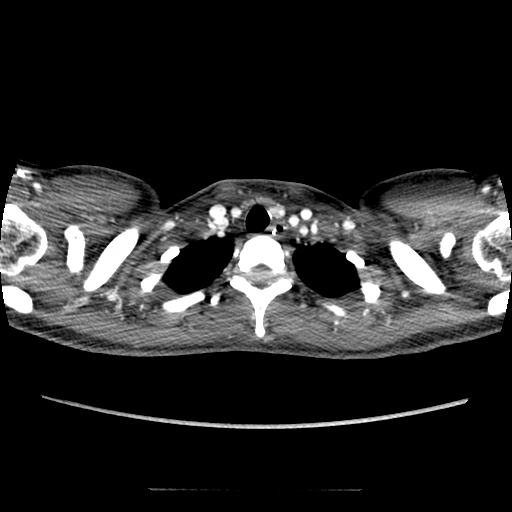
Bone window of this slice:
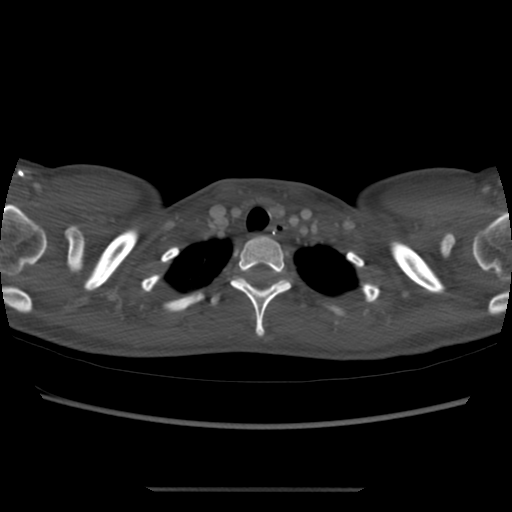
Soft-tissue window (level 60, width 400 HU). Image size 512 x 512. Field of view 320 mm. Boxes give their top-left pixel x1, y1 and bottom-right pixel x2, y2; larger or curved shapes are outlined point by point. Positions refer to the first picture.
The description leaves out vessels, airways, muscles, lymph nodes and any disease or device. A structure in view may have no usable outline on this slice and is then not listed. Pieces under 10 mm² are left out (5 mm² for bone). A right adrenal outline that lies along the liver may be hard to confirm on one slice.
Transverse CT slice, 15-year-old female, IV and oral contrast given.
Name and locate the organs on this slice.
| Structure | Location |
|---|---|
| Spinal canal | x1=249 y1=263 x2=272 y2=287 |
| Right lung | outline [238, 228, 243, 236, 236, 242, 231, 261, 214, 284, 181, 295, 169, 291, 164, 286, 162, 282, 164, 271, 189, 240, 212, 235, 223, 236] |
| Left lung | x1=294 y1=244 x2=357 y2=295 |
| Esophagus | x1=266 y1=220 x2=289 y2=237 |
| Skeleton | x1=0 y1=204 x2=47 y2=275; x1=3 y1=286 x2=31 y2=312; x1=65 y1=226 x2=84 y2=271; outline [132, 228, 137, 231, 137, 239, 131, 251, 104, 283, 90, 291, 86, 290, 84, 283, 103, 251, 117, 236]; x1=141 y1=274 x2=159 y2=291; x1=161 y1=246 x2=178 y2=263; outline [197, 292, 201, 293, 203, 297, 182, 311, 168, 311, 164, 307, 164, 305, 171, 300, 175, 300]; x1=212 y1=296 x2=217 y2=304; outline [256, 236, 268, 236, 280, 246, 283, 251, 284, 264, 282, 276, 291, 281, 291, 286, 274, 297, 268, 304, 263, 315, 264, 332, 261, 336, 256, 333, 254, 308, 249, 298, 230, 283, 234, 276, 241, 276, 254, 287, 263, 289, 282, 276, 272, 274, 271, 269, 264, 263, 253, 266, 249, 273, 240, 270, 238, 266, 239, 257, 236, 251, 241, 250, 246, 242]; x1=330 y1=306 x2=343 y2=315; x1=346 y1=251 x2=363 y2=267; x1=362 y1=282 x2=379 y2=303; outline [393, 241, 398, 241, 409, 246, 428, 265, 444, 287, 441, 293, 431, 293, 426, 291, 403, 272, 392, 255, 390, 245]; x1=440 y1=233 x2=455 y2=256; x1=472 y1=212 x2=511 y2=281; x1=488 y1=292 x2=507 y2=314 |
| Outer skin contour | outline [24, 163, 50, 168, 78, 164, 111, 168, 141, 179, 165, 203, 179, 201, 215, 182, 232, 178, 297, 182, 343, 201, 354, 202, 374, 184, 416, 170, 452, 168, 492, 172, 499, 180, 510, 211, 510, 302, 499, 327, 489, 335, 420, 353, 377, 359, 329, 359, 252, 351, 132, 357, 92, 353, 61, 345, 15, 327, 1, 300, 1, 210, 14, 173] |